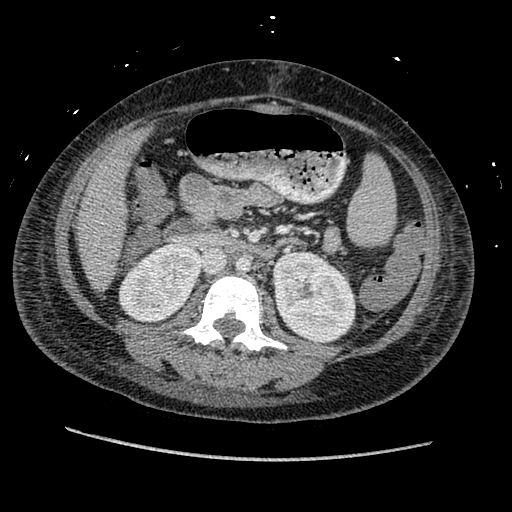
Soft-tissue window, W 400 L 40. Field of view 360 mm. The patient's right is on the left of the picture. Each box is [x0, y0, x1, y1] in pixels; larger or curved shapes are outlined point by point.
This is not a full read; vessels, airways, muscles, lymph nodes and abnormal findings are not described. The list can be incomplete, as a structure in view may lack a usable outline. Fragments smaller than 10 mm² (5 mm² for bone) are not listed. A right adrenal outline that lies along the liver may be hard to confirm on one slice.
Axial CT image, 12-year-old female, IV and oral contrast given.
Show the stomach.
Outline 224,108 268,114 308,114 327,122 341,135 346,150 346,170 339,187 324,201 301,204 260,181 225,179 201,169 186,145 186,126 196,114.
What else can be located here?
Liver: outline 154,124 159,125 141,144 127,172 127,228 108,290 101,297 88,282 78,254 74,236 78,207 90,176 101,159 127,135; [246, 102, 292, 113]
Right kidney: outline 168,244 184,244 199,254 201,267 193,288 182,306 168,318 158,322 134,319 121,307 120,287 127,274 140,261
Large intestine: outline 140,161 147,162 157,169 173,201 173,207 163,221 162,233 157,244 129,269 125,270 121,266 121,259 126,241 132,230 134,209 132,182 135,168; outline 410,222 420,222 426,231 425,249 417,277 407,294 395,305 381,311 368,309 361,301 362,285 369,276 383,270 398,230
Duodenum: outline 177,220 184,220 213,229 248,245 269,244 275,250 269,255 261,256 253,251 229,251 220,247 199,247 183,242 165,241 165,230 171,223
Small intestine: outline 191,172 202,175 213,184 224,184 234,188 246,188 252,183 259,183 280,196 283,202 267,208 245,207 239,217 227,220 219,218 213,223 202,223 182,210 179,205 181,177; [275, 238, 300, 246]; [322, 224, 341, 255]
Left kidney: outline 293,252 309,252 319,256 344,277 351,289 355,303 353,322 342,336 333,341 313,341 298,335 287,326 278,311 273,269 280,257
Spleen: outline 370,151 378,155 387,166 396,196 395,227 390,237 377,248 369,248 356,243 347,230 348,209 362,181 363,160
Skeleton: outline 226,276 241,278 251,283 258,296 260,331 266,337 286,346 285,349 266,345 258,350 250,350 243,343 234,341 234,338 245,330 245,324 231,309 211,324 221,339 203,344 184,332 199,322 203,311 203,300 211,286
Outer skin contour: outline 250,58 310,66 332,74 381,101 398,114 430,149 463,207 471,234 474,269 471,299 461,328 442,358 423,378 397,397 371,409 333,419 279,424 202,419 152,409 95,387 57,365 35,344 20,319 12,283 16,238 34,191 59,154 91,122 137,90 198,66